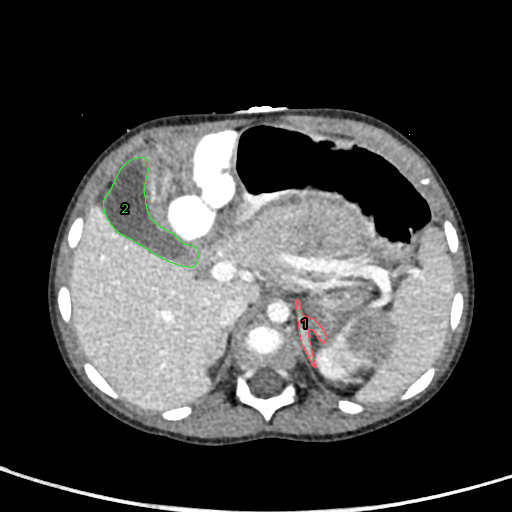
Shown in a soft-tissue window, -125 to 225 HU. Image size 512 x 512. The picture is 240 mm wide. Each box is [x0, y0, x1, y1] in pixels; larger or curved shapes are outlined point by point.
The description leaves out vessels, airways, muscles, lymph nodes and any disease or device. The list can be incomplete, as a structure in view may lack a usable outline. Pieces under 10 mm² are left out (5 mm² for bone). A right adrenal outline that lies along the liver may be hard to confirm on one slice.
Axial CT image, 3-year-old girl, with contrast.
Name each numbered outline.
1: left adrenal gland
2: gallbladder
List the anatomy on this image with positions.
Spinal canal: [249, 369, 282, 397]. Liver at outline 94,202 99,204 103,217 115,233 157,258 189,270 195,280 217,283 245,281 259,286 253,304 243,295 233,295 220,305 216,315 219,339 214,348 206,347 202,355 211,387 201,399 167,410 141,407 121,397 87,356 74,320 71,277 87,210. Gallbladder at outline 137,157 144,157 149,161 144,184 149,216 183,243 197,248 198,257 194,266 181,266 163,259 117,232 107,219 103,209 104,197 120,168. Spleen at outline 430,227 436,227 442,233 454,271 443,350 395,398 380,403 359,402 354,396 356,392 374,377 396,347 397,338 391,324 392,308 398,291 419,266 422,238. Stomach at outline 264,122 281,124 321,140 372,148 391,159 424,193 434,211 432,222 421,235 415,261 396,262 377,257 369,243 363,219 337,199 292,199 267,207 244,225 236,225 234,215 241,186 232,172 232,158 237,135 249,125. Pancreas at outline 303,199 333,200 352,211 363,224 365,248 343,258 303,257 281,252 283,264 274,269 255,269 229,259 217,259 212,254 221,240 264,211 with a hole 311,228 330,235 331,243 324,253 311,253 305,248 305,235. The duodenum is at outline 221,214 225,215 229,219 234,230 232,233 218,240 211,249 210,253 215,261 209,269 210,276 201,279 196,279 192,274 192,269 196,266 199,261 199,248 193,242 197,239 204,237 212,229 216,218. The small intestine is at outline 230,128 235,130 235,134 229,172 239,189 233,215 217,213 207,233 184,240 151,214 146,193 151,159 136,152 171,139. Large intestine at [105, 180, 112, 189]. The right adrenal gland is at [213, 331, 228, 358]. Left adrenal gland: outline 296,299 300,303 302,313 305,316 313,318 320,325 326,335 325,341 322,343 311,329 308,330 315,365 314,367 309,360 300,340 297,321. Right kidney at [204, 348, 213, 367]. Left kidney: outline 336,288 358,288 373,292 375,295 365,305 388,314 394,337 391,352 378,366 360,368 339,380 323,377 319,372 315,355 328,340 328,335 315,317 304,312 301,302 303,292 308,289; [306, 230, 329, 252]. Skeleton at [58, 288, 70, 320]; [68, 218, 83, 247]; [85, 364, 116, 397]; [163, 407, 190, 420]; outline 240,378 248,387 250,394 255,398 266,400 272,397 276,397 279,396 286,388 291,386 294,392 292,396 293,400 290,403 282,405 275,409 269,418 266,419 258,409 247,403 244,403 240,399 240,397 237,394 238,380; [248, 326, 280, 353]; [339, 401, 361, 413]; [402, 369, 433, 399]; [444, 221, 458, 251]; [450, 293, 463, 328]. Outer skin contour: outline 278,108 339,108 359,112 394,128 427,157 455,203 471,252 475,293 471,325 463,350 445,382 420,407 380,429 349,441 306,443 271,438 225,447 200,447 128,425 95,403 76,382 64,362 52,329 48,309 48,274 56,235 70,199 92,163 117,138 135,126 178,114 237,112 251,115 266,114.